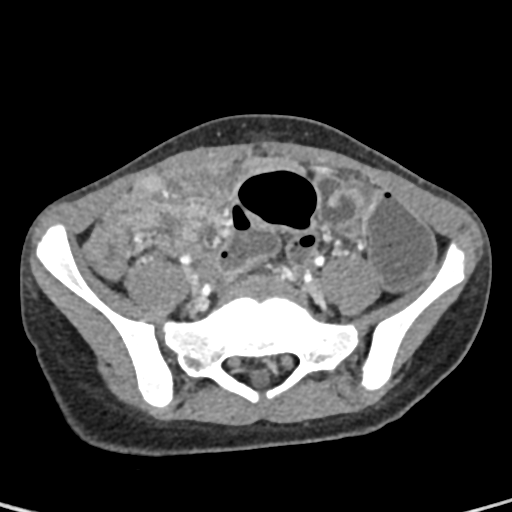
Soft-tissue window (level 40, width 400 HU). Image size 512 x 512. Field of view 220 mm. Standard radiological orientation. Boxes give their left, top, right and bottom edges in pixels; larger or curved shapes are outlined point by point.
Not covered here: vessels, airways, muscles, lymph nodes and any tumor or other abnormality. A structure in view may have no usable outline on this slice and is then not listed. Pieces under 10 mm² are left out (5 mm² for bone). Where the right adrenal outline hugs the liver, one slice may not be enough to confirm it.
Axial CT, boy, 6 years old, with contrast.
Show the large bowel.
Outline (120, 203) (124, 207) (125, 228) (128, 237) (128, 258) (122, 274) (116, 279) (108, 279) (87, 261) (83, 254) (83, 248) (101, 218) (111, 208); outline (273, 168) (298, 172) (310, 179) (317, 189) (315, 229) (319, 241) (311, 263) (301, 272) (291, 266) (285, 250) (291, 236) (285, 232) (278, 252) (241, 275) (222, 275) (216, 267) (216, 256) (230, 234) (230, 207) (236, 187) (249, 174); outline (350, 180) (390, 192) (431, 231) (435, 243) (435, 261) (429, 272) (413, 286) (390, 291) (375, 277) (368, 261) (362, 201) (348, 187).
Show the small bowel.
Outline (247, 157) (286, 158) (299, 162) (303, 169) (272, 166) (246, 173) (236, 182) (215, 222) (200, 229) (196, 241) (186, 247) (163, 250) (152, 230) (128, 230) (126, 195) (140, 180) (179, 166); outline (316, 171) (328, 171) (340, 176) (344, 180) (346, 188) (359, 200) (362, 232) (358, 237) (349, 238) (334, 233) (319, 220) (320, 190) (314, 180).
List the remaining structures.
Bone: outline (57, 225) (64, 228) (77, 270) (97, 298) (122, 317) (153, 326) (159, 352) (171, 374) (171, 399) (164, 406) (152, 405) (144, 398) (138, 387) (136, 371) (128, 349) (111, 321) (59, 280) (38, 257) (38, 244) (46, 232); outline (241, 297) (258, 303) (275, 297) (283, 298) (303, 308) (317, 322) (352, 325) (357, 332) (357, 343) (332, 369) (310, 371) (270, 398) (267, 392) (281, 385) (300, 364) (295, 353) (286, 351) (224, 358) (220, 367) (257, 394) (254, 402) (226, 389) (211, 377) (189, 375) (180, 365) (178, 353) (166, 343) (165, 324) (200, 321); outline (452, 244) (463, 253) (462, 280) (441, 293) (417, 315) (401, 339) (389, 377) (381, 386) (368, 389) (362, 384) (363, 367) (369, 356) (377, 326) (385, 319) (405, 309) (428, 288) (441, 269)
Body surface (skin): outline (242, 114) (291, 115) (327, 124) (447, 190) (468, 205) (483, 225) (491, 251) (490, 290) (479, 330) (461, 361) (426, 396) (398, 419) (363, 435) (171, 457) (140, 456) (96, 447) (80, 437) (62, 415) (24, 330) (19, 279) (20, 257) (27, 232) (41, 211) (61, 196) (112, 172) (187, 129) (217, 118)